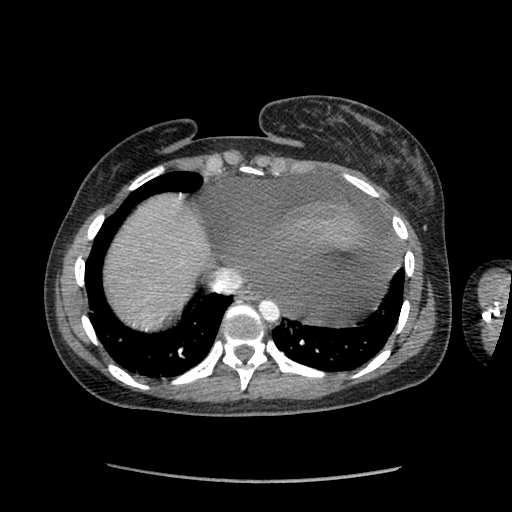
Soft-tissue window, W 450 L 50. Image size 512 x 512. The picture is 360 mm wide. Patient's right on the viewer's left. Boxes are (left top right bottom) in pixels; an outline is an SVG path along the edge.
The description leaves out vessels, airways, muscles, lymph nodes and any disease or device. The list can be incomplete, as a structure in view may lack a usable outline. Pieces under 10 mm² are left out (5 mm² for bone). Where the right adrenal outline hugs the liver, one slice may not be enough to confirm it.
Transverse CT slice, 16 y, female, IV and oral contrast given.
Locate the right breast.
Outline M184 118L192 120L197 125V130L190 138L149 160L96 203L84 207L76 206L74 198L80 186L96 164L112 148L151 126Z; about 19.6 cm² on this slice.
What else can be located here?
Right lung: outline M171 172H194L200 176L201 182L187 191L153 193L121 217L101 262V290L105 302L121 324L141 334H161L176 328L212 294L229 302L223 310L213 341L201 359L195 363L187 360L180 371L170 375L158 371L149 374L137 366L129 368L116 360L99 338L90 318L94 311L86 288V263L94 239L105 221L135 190Z with a hole M182 343L186 358L170 357L168 353Z; about 40.2 cm² on this slice
Liver: outline M162 193L183 194L203 232L212 259L206 275L181 313L159 329L142 331L125 324L111 308L104 288L103 268L108 250L125 220L142 203Z; about 53.8 cm² on this slice
Spinal canal: (234 345 253 360)
Esophagus: (237 288 257 300); about 1.1 cm² on this slice
Left breast: outline M295 96H324L359 102L398 122L420 143L433 163L441 187L440 213L433 218L420 217L365 174L265 132L259 124L262 108L270 102Z; about 54.3 cm² on this slice
Left lung: outline M399 270L404 272L405 285L397 322L384 346L363 365L350 371L326 372L291 359L276 346L271 332L284 319L316 326L344 327L354 324L377 307L390 280Z; about 28.8 cm² on this slice
Heart: outline M312 201L339 202L354 211L362 231L361 241L355 250L337 257H319L299 251L289 243L283 229L286 212L295 206Z; about 18.4 cm² on this slice
Skeleton: (73 256 84 285); outline M82 316H85L89 320L95 334L97 342L96 344L88 337L85 332L81 324Z; outline M99 215L103 216V221L94 236L91 239H89L87 237V230L89 225Z; outline M111 365L118 367L134 381L143 384L148 388L142 389L131 386L116 378L109 370V367Z; outline M159 167L163 168L161 172L148 179L136 188H129L132 183L140 176Z; outline M260 333H262L260 341L265 346L271 341L288 359L320 371L323 375L318 378H310L291 372H283L265 347L263 354L266 360L256 367L251 363L249 365L253 369V372L245 388L242 389L237 370L238 368H248V361L254 352L252 346L242 343L236 346L233 352L241 361L240 364L232 367L224 362L225 350L223 348L209 375L184 384H175L173 382L200 364L210 354L216 342L219 341L223 347L228 341L227 336L246 340L255 339Z; (227 306 252 318); (240 166 262 174); outline M345 174L363 180L370 185L378 195L372 196L366 193L347 180L344 176Z; outline M386 350H389V355L383 363L375 369L363 375L353 377L355 374L365 368L374 358Z; (392 216 408 238); outline M405 301L409 303L410 307L408 317L401 331L396 332L401 309Z; (404 251 414 275)
Outer skin contour: outline M306 95L336 96L370 106L402 125L425 149L441 183L449 277L457 298L480 266L492 260H510V296L491 353L484 359L476 357L456 326L439 365L422 382L356 405L291 415H186L121 407L91 394L70 374L58 356L44 309L48 256L86 175L115 145L154 124L191 117L199 125L197 130L205 136H250L257 131L260 114L266 105L283 98Z